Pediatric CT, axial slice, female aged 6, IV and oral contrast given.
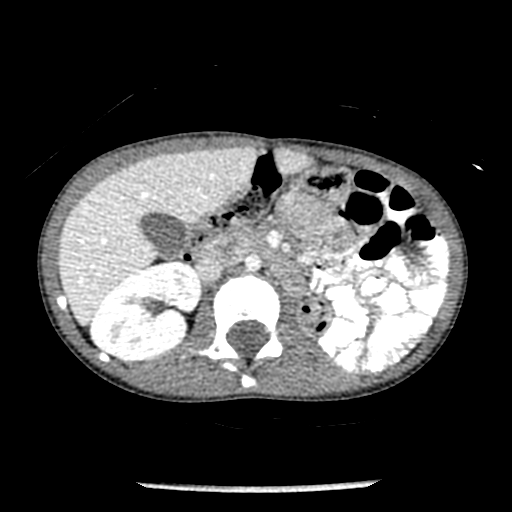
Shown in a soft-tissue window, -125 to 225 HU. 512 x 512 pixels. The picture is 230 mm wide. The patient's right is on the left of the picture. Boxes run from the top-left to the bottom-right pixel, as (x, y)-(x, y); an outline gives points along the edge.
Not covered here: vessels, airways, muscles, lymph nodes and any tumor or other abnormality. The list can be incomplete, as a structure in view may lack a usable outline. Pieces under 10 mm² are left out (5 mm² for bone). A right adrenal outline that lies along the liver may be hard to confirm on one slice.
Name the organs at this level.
Spinal canal, liver, gallbladder, small intestine, large intestine and right kidney.
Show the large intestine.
Outline (262, 152) (271, 155) (276, 173) (281, 176) (292, 176) (319, 165) (344, 166) (350, 171) (347, 191) (336, 203) (299, 190) (287, 191) (270, 213) (261, 219) (213, 237) (202, 243) (189, 260) (180, 260) (178, 253) (187, 240) (186, 225) (248, 185); outline (311, 298) (321, 298) (327, 300) (332, 308) (331, 325) (326, 333) (322, 336) (308, 335) (302, 330) (296, 319) (296, 306) (303, 300).
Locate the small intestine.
Outline (356, 169) (381, 174) (411, 194) (439, 226) (448, 246) (448, 282) (435, 321) (394, 363) (371, 373) (346, 370) (320, 347) (319, 340) (334, 325) (332, 304) (310, 285) (301, 256) (271, 224) (276, 204) (290, 192) (307, 192) (318, 200) (339, 205).
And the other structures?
- Spinal canal: outline (244, 321) (254, 321) (259, 323) (264, 328) (266, 334) (266, 340) (264, 345) (258, 351) (248, 355) (237, 353) (227, 340) (228, 329) (231, 326)
- Liver: outline (244, 147) (256, 147) (248, 188) (185, 222) (165, 210) (149, 209) (140, 215) (139, 229) (155, 244) (159, 255) (117, 285) (82, 327) (66, 297) (58, 263) (62, 229) (81, 201) (110, 175) (148, 158); outline (274, 148) (301, 152) (308, 154) (314, 158) (311, 162) (306, 165) (282, 175) (278, 169)
- Gallbladder: outline (150, 211) (163, 212) (176, 218) (183, 224) (185, 238) (181, 247) (174, 254) (163, 255) (159, 251) (154, 241) (142, 230) (141, 217) (146, 212)
- Right kidney: outline (163, 263) (183, 264) (197, 275) (199, 297) (191, 311) (158, 303) (148, 306) (157, 313) (165, 310) (179, 312) (186, 324) (181, 339) (160, 356) (142, 361) (121, 359) (104, 351) (93, 340) (91, 331) (102, 304) (123, 281) (148, 266)
- Bones: (58, 298)-(65, 306); (102, 355)-(107, 359); outline (244, 278) (264, 281) (273, 289) (279, 304) (274, 328) (269, 329) (257, 319) (241, 319) (234, 322) (227, 329) (225, 340) (234, 350) (236, 356) (234, 358) (214, 359) (202, 353) (214, 342) (216, 335) (214, 299) (220, 289) (230, 281); (242, 375)-(253, 387); (257, 337)-(281, 358)
- Skin surface: outline (207, 130) (271, 138) (307, 138) (352, 146) (411, 170) (441, 195) (463, 235) (468, 262) (467, 282) (461, 307) (449, 334) (421, 368) (387, 389) (352, 399) (317, 402) (238, 399) (180, 403) (124, 390) (94, 373) (70, 351) (47, 315) (37, 275) (40, 233) (58, 193) (82, 166) (109, 150) (147, 138)